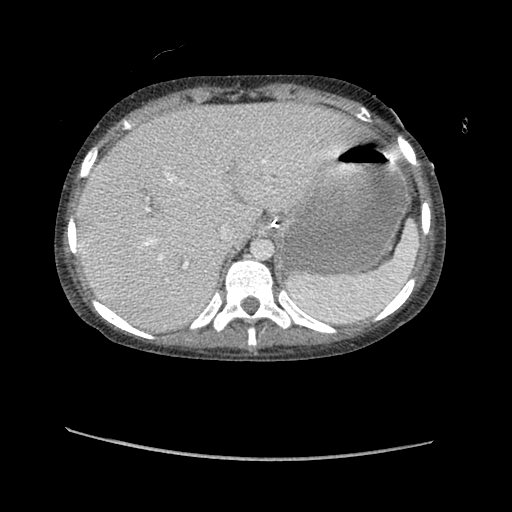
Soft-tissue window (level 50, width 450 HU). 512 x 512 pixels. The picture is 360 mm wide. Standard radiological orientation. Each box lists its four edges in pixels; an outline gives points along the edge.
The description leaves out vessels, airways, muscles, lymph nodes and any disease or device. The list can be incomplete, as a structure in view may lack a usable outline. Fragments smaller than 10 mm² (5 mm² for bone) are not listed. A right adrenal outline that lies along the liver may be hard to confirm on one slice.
Axial CT image, male, 12 years old.
Structures:
Liver: outline (260, 102) (321, 104) (363, 123) (380, 137) (357, 139) (340, 149) (289, 211) (263, 212) (246, 240) (228, 252) (207, 302) (190, 323) (167, 332) (151, 332) (135, 326) (94, 294) (80, 263) (78, 208) (93, 170) (124, 135) (154, 116) (181, 107). The spinal canal is at left=241, top=297, right=259, bottom=312. Esophagus: left=259, top=214, right=283, bottom=236. The stomach is at outline (366, 139) (382, 141) (399, 162) (407, 179) (408, 203) (389, 250) (374, 266) (358, 272) (334, 275) (286, 272) (279, 253) (282, 227) (330, 162) (348, 146). Spleen: outline (409, 218) (417, 227) (417, 254) (405, 282) (378, 313) (360, 321) (334, 324) (313, 316) (292, 299) (286, 285) (290, 275) (330, 278) (363, 274) (379, 267) (394, 254) (404, 224). Bones at left=67, top=219, right=76, bottom=252; outline (94, 149) (96, 150) (97, 154) (95, 160) (89, 169) (88, 173) (84, 176) (81, 176) (80, 173) (82, 164) (86, 156); outline (95, 301) (107, 307) (133, 328) (144, 333) (147, 333) (151, 337) (146, 338) (136, 335) (109, 322) (97, 311) (94, 306); outline (240, 261) (256, 262) (268, 269) (272, 282) (273, 302) (278, 308) (285, 310) (278, 299) (283, 290) (302, 311) (334, 330) (320, 332) (295, 323) (291, 318) (290, 324) (284, 328) (269, 317) (253, 317) (260, 306) (259, 300) (253, 295) (248, 295) (240, 301) (240, 306) (248, 317) (233, 317) (220, 330) (214, 327) (213, 318) (204, 325) (193, 328) (191, 326) (193, 321) (209, 304) (216, 292) (220, 296) (221, 303) (215, 314) (223, 310) (227, 303) (228, 270) (234, 263); left=248, top=329, right=255, bottom=345; left=357, top=108, right=369, bottom=120; outline (410, 280) (413, 280) (413, 287) (404, 302) (391, 313) (380, 319) (376, 319) (378, 315) (384, 310) (406, 283); outline (399, 137) (406, 141) (413, 150) (416, 162) (414, 164) (405, 157) (399, 147); left=421, top=203, right=430, bottom=233. Skin surface at outline (244, 74) (307, 74) (354, 84) (374, 95) (396, 114) (433, 166) (445, 214) (445, 250) (439, 278) (418, 313) (369, 345) (338, 355) (289, 361) (224, 361) (161, 355) (109, 339) (81, 318) (66, 297) (54, 257) (58, 205) (70, 166) (99, 120) (123, 98) (152, 84) (191, 76).